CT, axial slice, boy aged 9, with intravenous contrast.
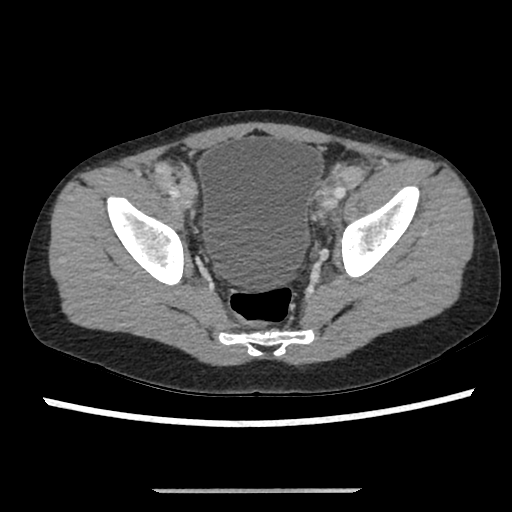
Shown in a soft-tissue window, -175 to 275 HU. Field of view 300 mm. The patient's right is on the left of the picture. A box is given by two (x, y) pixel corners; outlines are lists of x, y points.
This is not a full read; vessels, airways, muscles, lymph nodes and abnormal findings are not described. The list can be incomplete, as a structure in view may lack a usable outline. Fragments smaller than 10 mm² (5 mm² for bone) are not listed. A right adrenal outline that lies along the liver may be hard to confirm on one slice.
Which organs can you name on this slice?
Large bowel and bladder.
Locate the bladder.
Outline (247, 136) (294, 140) (315, 148) (323, 161) (322, 174) (307, 202) (308, 246) (300, 267) (285, 281) (257, 289) (229, 283) (212, 264) (203, 237) (203, 194) (197, 168) (199, 157) (210, 148).
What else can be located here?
Large bowel: outline (282, 284) (289, 284) (294, 291) (291, 314) (283, 323) (265, 327) (249, 327) (239, 322) (228, 309) (228, 294) (232, 289) (258, 291)
Bone: outline (110, 197) (125, 198) (136, 209) (165, 224) (176, 233) (182, 245) (184, 258) (182, 275) (177, 283) (166, 284) (156, 279) (125, 248) (110, 221) (107, 209) (107, 200); outline (305, 330) (312, 331) (313, 339) (309, 343) (290, 343) (284, 348) (285, 351) (280, 355) (275, 355) (274, 352) (282, 345) (281, 342) (267, 344) (248, 341) (248, 344) (254, 349) (261, 352) (259, 355) (251, 355) (248, 353) (248, 347) (245, 344) (225, 344) (222, 343) (219, 339) (219, 335) (221, 333) (233, 335) (249, 335) (255, 333) (264, 334) (266, 332) (270, 333) (276, 331) (301, 332); outline (407, 186) (414, 186) (419, 193) (408, 226) (369, 270) (360, 276) (351, 276) (344, 267) (341, 253) (341, 239) (345, 229) (354, 221) (385, 205)
Body surface (skin): outline (241, 110) (287, 110) (332, 118) (413, 142) (450, 162) (481, 200) (497, 242) (500, 293) (489, 320) (472, 336) (426, 366) (373, 387) (329, 395) (214, 397) (178, 393) (126, 379) (45, 346) (28, 323) (22, 279) (36, 220) (56, 186) (80, 163) (103, 150) (188, 120)